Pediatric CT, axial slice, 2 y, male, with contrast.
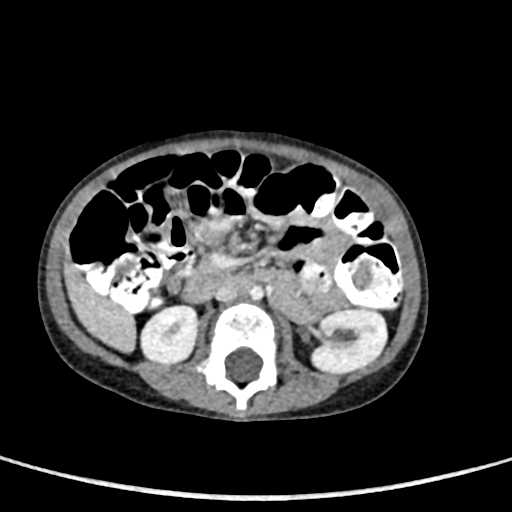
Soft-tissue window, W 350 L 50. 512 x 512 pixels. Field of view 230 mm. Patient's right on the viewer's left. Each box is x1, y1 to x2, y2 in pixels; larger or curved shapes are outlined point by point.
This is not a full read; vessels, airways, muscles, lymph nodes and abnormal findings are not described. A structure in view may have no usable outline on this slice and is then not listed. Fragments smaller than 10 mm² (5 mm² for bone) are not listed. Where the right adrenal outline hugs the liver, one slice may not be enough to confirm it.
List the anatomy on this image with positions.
Liver: outline [65, 255, 74, 269, 94, 290, 119, 304, 131, 314, 135, 326, 135, 344, 131, 352, 122, 351, 103, 342, 79, 320, 66, 288, 63, 271]; about 6.3 cm² on this slice
Small intestine: outline [222, 147, 263, 150, 273, 162, 274, 168, 260, 179, 249, 199, 253, 214, 267, 220, 321, 221, 328, 218, 351, 236, 333, 269, 303, 254, 295, 255, 288, 262, 289, 273, 303, 294, 329, 294, 337, 288, 351, 307, 331, 311, 309, 323, 296, 323, 270, 303, 272, 287, 267, 282, 256, 283, 244, 298, 238, 298, 225, 284, 205, 302, 172, 303, 168, 300, 163, 290, 165, 270, 160, 255, 134, 233, 128, 207, 103, 183, 118, 170, 148, 156]; about 48.3 cm² on this slice
Large intestine: outline [102, 187, 110, 190, 124, 204, 131, 231, 161, 261, 162, 291, 166, 303, 156, 309, 132, 313, 93, 287, 68, 256, 70, 227, 83, 205]; outline [306, 160, 325, 165, 344, 185, 362, 193, 385, 224, 387, 238, 397, 250, 403, 274, 403, 299, 398, 308, 357, 306, 337, 286, 329, 292, 309, 294, 296, 283, 290, 268, 295, 257, 304, 256, 332, 271, 352, 236, 329, 217, 315, 220, 260, 216, 252, 210, 250, 200, 267, 174]; about 38.9 cm² on this slice
Right kidney: outline [177, 305, 189, 306, 196, 313, 197, 329, 193, 348, 185, 359, 175, 363, 164, 364, 152, 361, 143, 354, 140, 346, 143, 327, 159, 311]; about 5.5 cm² on this slice
Left kidney: outline [351, 309, 369, 309, 382, 315, 386, 327, 386, 341, 383, 349, 374, 360, 352, 371, 333, 373, 320, 369, 311, 359, 316, 348, 325, 344, 352, 340, 358, 335, 358, 331, 351, 328, 323, 330, 319, 326, 321, 321, 332, 313]; about 6.8 cm² on this slice
Skeleton: outline [239, 304, 255, 306, 268, 316, 273, 327, 275, 347, 273, 356, 275, 381, 264, 389, 254, 392, 246, 400, 243, 408, 237, 406, 236, 399, 231, 393, 208, 382, 202, 370, 210, 357, 216, 324, 220, 316, 227, 309] with a hole [243, 345, 252, 348, 261, 356, 263, 366, 255, 381, 239, 389, 225, 377, 223, 361, 232, 350]
Outer skin contour: outline [206, 128, 271, 131, 325, 146, 374, 171, 403, 201, 415, 224, 425, 259, 427, 318, 420, 345, 410, 365, 400, 379, 378, 398, 349, 411, 315, 418, 229, 421, 199, 417, 148, 407, 100, 387, 73, 370, 54, 348, 40, 314, 37, 271, 45, 234, 61, 203, 80, 181, 109, 160, 160, 138]